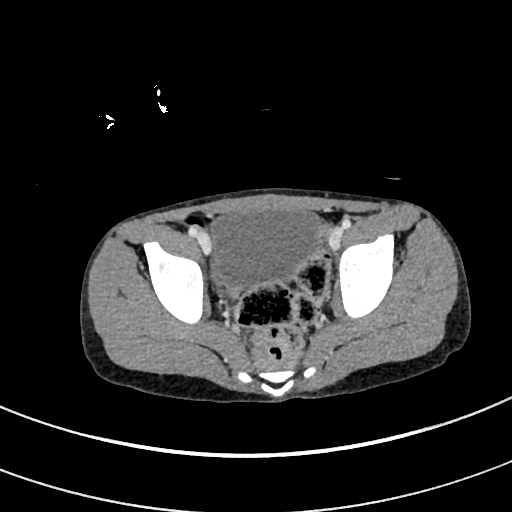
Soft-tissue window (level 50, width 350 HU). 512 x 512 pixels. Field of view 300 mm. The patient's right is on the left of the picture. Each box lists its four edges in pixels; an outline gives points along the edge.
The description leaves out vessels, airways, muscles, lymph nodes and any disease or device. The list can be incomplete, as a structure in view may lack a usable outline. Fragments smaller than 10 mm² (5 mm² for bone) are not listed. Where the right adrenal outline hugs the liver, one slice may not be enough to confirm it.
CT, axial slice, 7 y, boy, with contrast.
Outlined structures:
The small intestine is at left=182, top=214, right=207, bottom=230; left=210, top=262, right=221, bottom=286. Urinary bladder at outline (248, 208) (296, 208) (314, 212) (321, 223) (320, 248) (290, 277) (243, 289) (227, 287) (217, 270) (211, 223) (221, 214). Large intestine at outline (324, 249) (331, 254) (330, 274) (321, 311) (314, 323) (247, 327) (236, 321) (234, 308) (237, 301) (229, 292) (290, 279) (304, 262); left=323, top=222, right=333, bottom=241. The rectum is at left=249, top=327, right=303, bottom=368. The bones are at outline (147, 242) (157, 242) (165, 252) (191, 260) (198, 265) (202, 276) (202, 312) (197, 321) (188, 323) (177, 318) (159, 300) (151, 280) (144, 249) (144, 244); left=238, top=372, right=250, bottom=381; left=260, top=371, right=292, bottom=381; left=262, top=380, right=293, bottom=395; left=304, top=368, right=314, bottom=377; outline (385, 235) (393, 237) (391, 281) (384, 296) (372, 310) (362, 316) (352, 317) (345, 310) (342, 300) (339, 271) (342, 254) (351, 246) (371, 243). Skin surface: outline (253, 188) (305, 188) (394, 198) (430, 212) (453, 238) (463, 262) (471, 308) (469, 332) (463, 344) (435, 369) (398, 383) (337, 397) (276, 404) (170, 399) (121, 387) (103, 379) (86, 356) (80, 331) (82, 278) (88, 259) (101, 238) (120, 221) (146, 210).